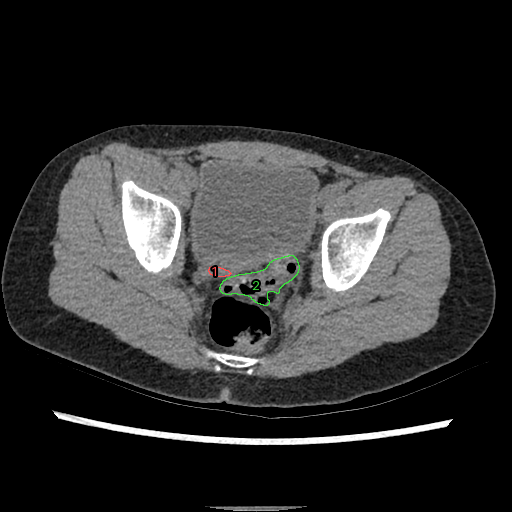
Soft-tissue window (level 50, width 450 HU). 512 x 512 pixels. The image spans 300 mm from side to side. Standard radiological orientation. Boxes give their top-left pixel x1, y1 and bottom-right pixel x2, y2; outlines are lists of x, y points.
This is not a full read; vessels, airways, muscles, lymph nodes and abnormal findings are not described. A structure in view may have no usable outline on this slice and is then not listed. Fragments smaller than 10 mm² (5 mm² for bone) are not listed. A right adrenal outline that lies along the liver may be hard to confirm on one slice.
Transverse CT slice, female, 9 years old.
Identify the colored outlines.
1: uterus and cervix
2: large intestine
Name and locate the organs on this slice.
- Urinary bladder: outline [210, 160, 302, 168, 314, 173, 317, 178, 315, 219, 305, 243, 296, 251, 240, 270, 198, 253, 192, 243, 191, 216, 200, 183, 200, 167]
- Rectum: outline [224, 295, 256, 304, 268, 313, 273, 328, 266, 345, 260, 351, 247, 353, 229, 349, 216, 344, 210, 338, 207, 328, 209, 310, 214, 299]
- Uterus and cervix: x1=208 y1=266 x2=231 y2=276
- Large intestine: outline [288, 255, 293, 255, 297, 259, 299, 265, 298, 272, 279, 289, 278, 293, 273, 291, 267, 293, 267, 298, 269, 300, 267, 305, 257, 303, 247, 295, 236, 293, 225, 294, 220, 291, 220, 284, 226, 278, 262, 270, 272, 260]
- Skeleton: outline [125, 181, 132, 181, 139, 188, 169, 200, 180, 214, 181, 225, 176, 251, 171, 263, 157, 272, 148, 271, 140, 263, 128, 242, 122, 217, 122, 184]; outline [210, 352, 213, 354, 227, 354, 250, 358, 256, 361, 251, 365, 238, 367, 224, 363, 214, 356, 209, 355, 208, 354]; outline [380, 208, 387, 211, 390, 218, 367, 269, 358, 281, 345, 290, 337, 291, 328, 287, 323, 278, 321, 266, 321, 242, 324, 232, 332, 223, 340, 219, 360, 217]
- Outer skin contour: outline [138, 124, 206, 124, 289, 131, 388, 154, 415, 166, 449, 191, 476, 225, 495, 288, 493, 313, 487, 327, 462, 356, 405, 384, 339, 405, 293, 409, 253, 409, 175, 399, 124, 383, 28, 344, 12, 327, 1, 298, 1, 258, 24, 201, 39, 174, 62, 151, 101, 132]